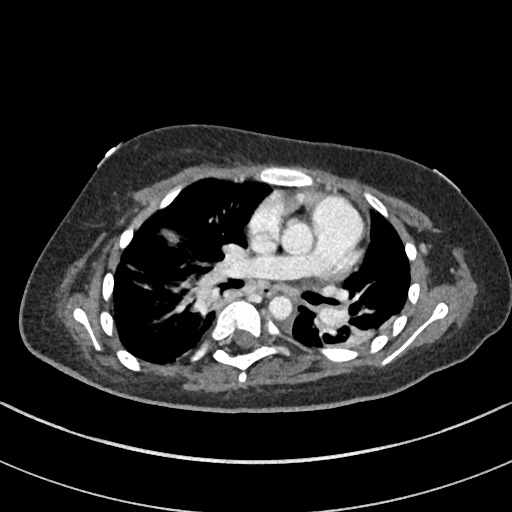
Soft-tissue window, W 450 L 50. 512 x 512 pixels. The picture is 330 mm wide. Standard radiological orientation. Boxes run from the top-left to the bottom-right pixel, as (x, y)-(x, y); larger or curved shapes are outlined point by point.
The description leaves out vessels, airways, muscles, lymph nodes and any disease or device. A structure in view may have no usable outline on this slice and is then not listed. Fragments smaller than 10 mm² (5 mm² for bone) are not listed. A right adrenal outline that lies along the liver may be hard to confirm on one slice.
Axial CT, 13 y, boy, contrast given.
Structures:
Right lung: outline (210, 178) (233, 184) (257, 183) (261, 186) (261, 198) (241, 229) (245, 240) (243, 245) (230, 241) (219, 247) (221, 257) (218, 259) (189, 260) (190, 265) (204, 270) (194, 271) (182, 279) (171, 279) (159, 285) (147, 281) (136, 283) (145, 290) (157, 292) (159, 298) (155, 304) (168, 308) (153, 320) (155, 324) (172, 317) (177, 320) (182, 314) (194, 315) (200, 331) (195, 343) (172, 361) (148, 361) (133, 354) (120, 339) (114, 305) (116, 271) (124, 251) (145, 223) (187, 187) with a hole (216, 214) (220, 222) (209, 223) (209, 217) with a hole (164, 225) (186, 236) (178, 249) (163, 245) (158, 232). The vertebral canal is at outline (239, 331) (245, 331) (253, 337) (253, 344) (250, 347) (243, 348) (234, 341) (234, 335). Heart: outline (299, 187) (338, 190) (355, 199) (367, 213) (369, 231) (365, 251) (346, 274) (333, 281) (311, 285) (282, 281) (262, 267) (251, 249) (248, 224) (257, 206) (275, 192). Esophagus at (256, 286)-(276, 296). Left lung: outline (302, 306) (307, 308) (314, 314) (313, 323) (320, 335) (334, 335) (340, 328) (345, 326) (348, 329) (345, 338) (342, 341) (334, 343) (323, 343) (319, 346) (308, 346) (295, 339) (292, 334) (292, 327) (294, 320) (298, 314) (298, 309); outline (372, 212) (383, 216) (397, 232) (409, 263) (410, 281) (405, 303) (399, 312) (375, 328) (361, 329) (350, 323) (350, 306) (358, 297) (351, 297) (343, 283) (359, 268) (363, 260) (369, 241). Bone: outline (76, 308) (82, 310) (86, 315) (89, 326) (99, 346) (99, 349) (95, 347) (86, 327) (73, 316) (73, 312); (100, 312)-(112, 335); (102, 274)-(113, 299); outline (120, 350) (129, 353) (135, 358) (139, 367) (137, 370) (130, 369) (121, 362) (117, 355) (117, 353); (119, 229)-(132, 247); (160, 188)-(179, 207); (193, 349)-(204, 359); outline (238, 301) (243, 301) (250, 304) (257, 312) (259, 316) (259, 334) (256, 336) (251, 332) (238, 327) (235, 324) (231, 333) (221, 339) (216, 339) (213, 336) (213, 333) (218, 323) (220, 314) (231, 303); outline (264, 346) (268, 348) (273, 348) (275, 352) (260, 357) (253, 361) (245, 369) (241, 369) (234, 365) (223, 363) (218, 361) (214, 357) (214, 354) (217, 350) (222, 350) (230, 357) (236, 357) (250, 354); outline (274, 168) (295, 170) (301, 172) (311, 179) (311, 183) (308, 185) (299, 186) (283, 185) (271, 183) (261, 178) (261, 174) (263, 171); (268, 321)-(278, 333); outline (327, 348) (347, 349) (356, 352) (357, 354) (353, 358) (348, 360) (334, 361) (331, 360) (322, 351); (365, 194)-(387, 215); (371, 335)-(387, 352); outline (439, 303) (443, 303) (447, 306) (447, 313) (442, 318) (438, 318) (431, 321) (398, 354) (388, 362) (382, 363) (387, 357) (399, 349) (414, 332) (431, 317) (433, 311); (393, 316)-(406, 335); (406, 243)-(416, 259); (408, 283)-(419, 303). Body surface (skin) at outline (179, 124) (227, 126) (313, 142) (377, 149) (439, 172) (459, 189) (484, 220) (510, 264) (510, 318) (466, 359) (404, 391) (374, 401) (318, 411) (224, 414) (159, 407) (100, 391) (42, 363) (26, 347) (19, 328) (22, 296) (40, 254) (112, 148) (142, 133).